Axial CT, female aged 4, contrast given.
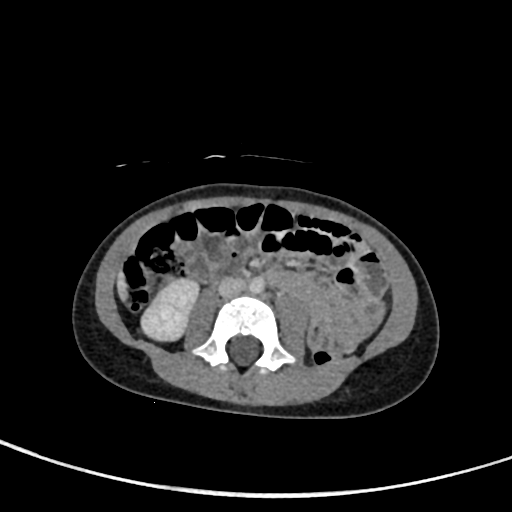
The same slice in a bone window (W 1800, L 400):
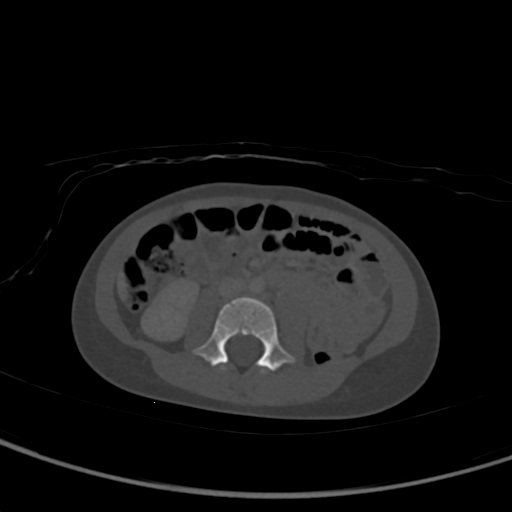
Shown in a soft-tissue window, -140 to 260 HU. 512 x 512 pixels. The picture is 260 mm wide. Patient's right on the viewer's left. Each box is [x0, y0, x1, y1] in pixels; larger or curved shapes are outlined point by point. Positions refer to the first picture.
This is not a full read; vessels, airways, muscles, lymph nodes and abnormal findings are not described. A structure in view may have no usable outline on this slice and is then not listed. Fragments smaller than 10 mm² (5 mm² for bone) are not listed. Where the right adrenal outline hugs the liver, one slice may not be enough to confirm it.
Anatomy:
[{"structure": "liver", "location": ["[118, 271, 127, 302]"]},
{"structure": "large bowel", "location": ["outline 185,212 191,212 197,221 197,237 194,240 175,241 169,247 183,258 189,273 164,284 141,313 130,312 124,304 128,300 128,283 122,268 124,260 147,230", "[312, 350, 343, 366]"]},
{"structure": "right kidney", "location": ["[141, 278, 199, 341]"]},
{"structure": "small bowel", "location": ["outline 252,202 272,202 295,212 345,224 359,233 383,262 388,273 385,316 351,353 310,349 307,344 309,314 306,305 286,291 269,288 263,278 267,270 279,266 306,275 322,288 329,288 334,284 336,274 321,261 252,255 244,261 241,275 226,275 206,285 190,276 188,262 172,245 198,239 200,226 193,210"]},
{"structure": "bone", "location": ["outline 241,297 259,300 271,310 279,345 293,357 292,362 284,362 274,370 261,374 256,362 264,352 264,345 251,333 245,335 238,332 225,342 224,349 228,360 224,364 226,368 224,370 220,369 219,363 213,366 194,352 212,335 223,306"]},
{"structure": "body surface (skin)", "location": ["outline 212,183 288,186 326,194 362,210 395,234 420,265 437,310 437,353 422,384 405,399 375,413 332,419 297,419 228,413 154,399 128,391 93,369 78,347 72,324 76,287 92,254 119,223 144,206 174,192"]}]